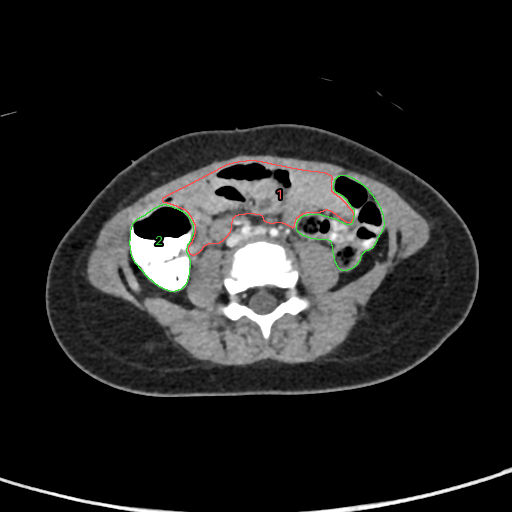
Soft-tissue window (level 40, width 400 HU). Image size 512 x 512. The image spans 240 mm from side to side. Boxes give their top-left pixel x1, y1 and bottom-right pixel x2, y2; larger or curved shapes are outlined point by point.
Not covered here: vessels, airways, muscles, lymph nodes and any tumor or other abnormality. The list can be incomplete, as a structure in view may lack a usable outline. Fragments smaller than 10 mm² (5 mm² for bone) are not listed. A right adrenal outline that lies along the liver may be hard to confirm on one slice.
Pediatric CT, axial slice, boy aged 2, with contrast.
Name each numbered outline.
1: small bowel
2: large bowel
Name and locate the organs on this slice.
[{"structure": "small bowel", "location": ["outline [246, 160, 331, 175, 331, 190, 352, 210, 351, 222, 326, 209, 303, 213, 296, 218, 292, 228, 281, 222, 266, 222, 259, 214, 239, 214, 232, 219, 230, 232, 222, 241, 209, 243, 198, 253, 190, 254, 188, 246, 194, 236, 195, 225, 184, 209, 163, 202, 162, 198, 226, 164]"]},
{"structure": "large bowel", "location": ["outline [162, 204, 185, 212, 193, 224, 193, 234, 186, 249, 190, 259, 188, 279, 181, 289, 175, 291, 164, 289, 149, 279, 134, 262, 130, 253, 132, 223]", "outline [339, 175, 350, 176, 363, 184, 379, 204, 384, 220, 383, 229, 373, 247, 366, 250, 358, 263, 347, 270, 337, 267, 329, 240, 310, 238, 296, 230, 297, 220, 307, 214, 321, 214, 346, 224, 352, 222, 354, 210, 333, 189, 334, 179]"]},
{"structure": "bone", "location": ["outline [259, 242, 275, 244, 283, 249, 285, 258, 289, 261, 290, 270, 297, 272, 297, 279, 294, 285, 292, 287, 281, 287, 267, 283, 250, 286, 233, 294, 230, 293, 224, 281, 232, 277, 231, 271, 235, 258, 234, 255, 246, 245]", "outline [292, 297, 304, 301, 306, 303, 305, 307, 295, 314, 285, 312, 274, 320, 270, 326, 269, 334, 267, 337, 264, 336, 260, 326, 247, 316, 242, 315, 237, 319, 233, 320, 224, 312, 224, 308, 226, 308, 231, 303, 235, 302, 241, 306, 245, 306, 258, 315, 266, 315, 271, 313, 279, 305, 286, 302]"]},
{"structure": "body surface (skin)", "location": ["outline [266, 124, 301, 124, 358, 142, 424, 180, 453, 207, 471, 235, 479, 266, 475, 297, 463, 322, 414, 367, 385, 381, 343, 391, 305, 395, 156, 397, 117, 389, 83, 371, 60, 346, 46, 310, 48, 270, 64, 235, 98, 193, 121, 170, 149, 150, 192, 132]"]}]